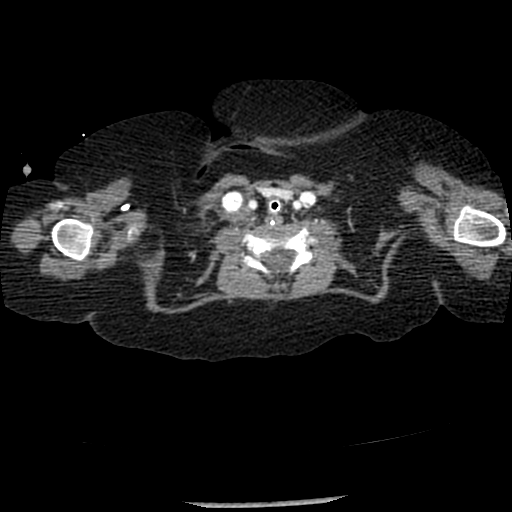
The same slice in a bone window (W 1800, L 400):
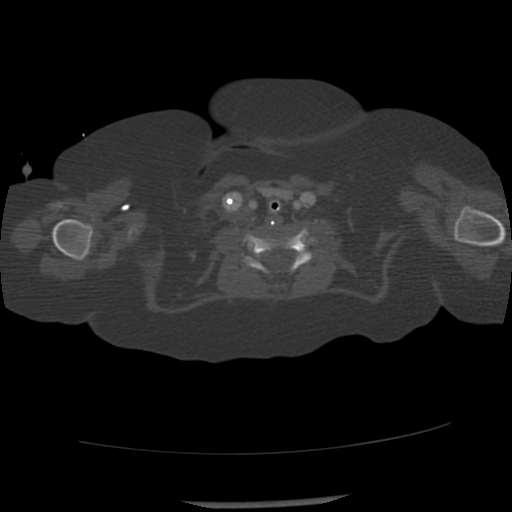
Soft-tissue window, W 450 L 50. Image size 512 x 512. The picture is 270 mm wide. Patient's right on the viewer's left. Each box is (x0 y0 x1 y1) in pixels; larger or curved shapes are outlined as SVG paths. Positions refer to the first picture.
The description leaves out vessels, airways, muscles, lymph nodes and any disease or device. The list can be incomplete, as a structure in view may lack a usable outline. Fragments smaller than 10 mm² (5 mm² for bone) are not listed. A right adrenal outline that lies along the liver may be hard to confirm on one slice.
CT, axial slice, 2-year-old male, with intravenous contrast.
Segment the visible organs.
[{"structure": "spinal canal", "location": ["(262 248 294 269)"]},
{"structure": "esophagus", "location": ["(264 215 282 226)"]},
{"structure": "bones", "location": ["(52 219 92 259)", "outline M247 234L268 241L274 240L272 242L276 245H274L268 250L267 249L261 252L258 256L249 248L247 244L248 241H244V238Z", "(244 256 266 271)", "outline M304 228L308 233L305 237V249L311 253V258L294 270H291L290 268L298 253L294 249L285 247L282 242H286L288 238H291L296 235Z", "(454 206 505 246)"]},
{"structure": "skin surface", "location": ["outline M248 79L322 82L345 92L367 108L408 110L434 118L476 146L495 172L510 210V299L503 313L494 321L484 323L440 313L388 341L347 335L297 355L205 361L117 345L83 325L27 317L4 301L0 271L1 212L18 183L27 179H44L65 151L105 126L160 111L204 115L223 89Z"]}]